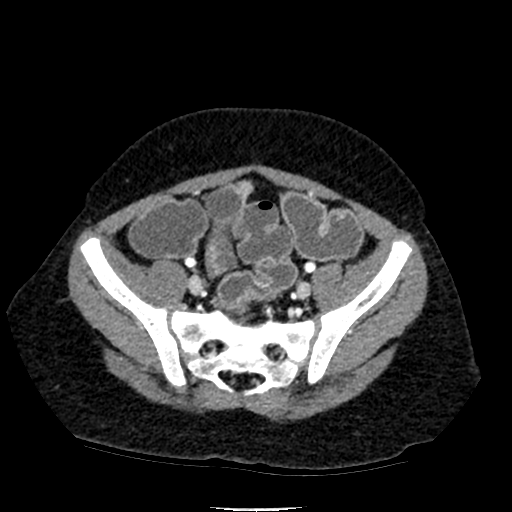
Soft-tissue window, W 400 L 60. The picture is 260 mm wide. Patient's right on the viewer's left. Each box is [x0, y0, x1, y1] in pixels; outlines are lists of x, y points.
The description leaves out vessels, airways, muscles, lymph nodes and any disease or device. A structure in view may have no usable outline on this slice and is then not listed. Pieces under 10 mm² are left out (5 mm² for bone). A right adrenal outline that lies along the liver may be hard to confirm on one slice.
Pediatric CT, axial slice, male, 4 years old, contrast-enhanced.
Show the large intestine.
Outline 289,191 318,200 328,211 332,208 349,210 363,229 363,239 357,253 349,258 315,260 293,249 290,257 298,269 295,281 275,298 267,300 266,291 253,269 237,254 237,240 230,231 230,224 244,207 259,200 273,202 279,221 284,224 280,199; 21.5 cm².
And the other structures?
Small intestine: outline 248,178 253,181 254,189 248,194 245,203 230,219 217,221 210,218 192,255 150,258 139,254 130,245 127,236 130,224 155,199 161,196 170,196 179,201 194,198 203,205 204,197 212,190; [204, 238, 239, 279]; 16.7 cm²
Urinary bladder: [209, 221, 228, 239]
Rectum: [217, 271, 264, 313]; 3.7 cm²
Bones: outline 90,238 99,240 102,253 110,267 137,297 154,308 165,309 168,331 176,342 179,364 185,380 182,385 175,385 167,378 153,340 143,324 129,309 112,297 94,275 80,248; outline 175,311 201,314 219,311 232,323 250,328 258,328 269,321 286,324 311,320 314,333 306,356 302,361 294,362 297,370 287,384 261,393 246,394 266,380 263,374 221,369 217,376 229,391 194,374 188,367 189,362 197,358 207,360 211,354 217,356 228,345 220,339 211,338 205,340 195,354 184,351 171,327 with a hole 270,342 283,347 289,359 269,361 261,347; outline 395,241 403,241 411,248 400,272 389,289 348,328 350,331 347,331 339,341 322,376 311,383 308,380 308,366 313,345 321,329 320,318 350,302 369,284 382,268
Skin surface: outline 215,107 293,108 335,118 378,143 417,188 431,231 457,288 478,369 475,384 465,401 430,439 385,461 330,470 292,470 228,461 165,458 119,450 79,437 64,424 38,389 10,324 9,307 15,293 64,232 95,180 128,146 163,122